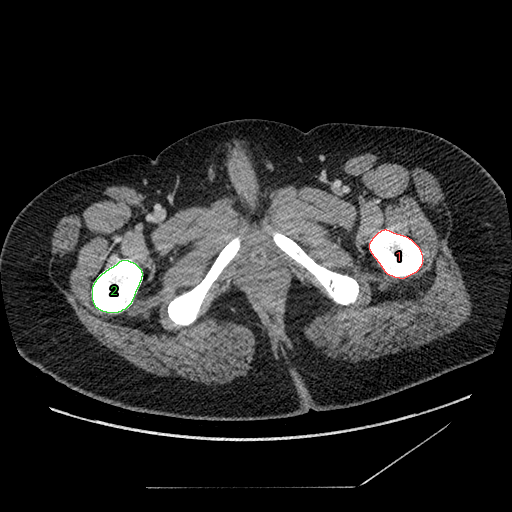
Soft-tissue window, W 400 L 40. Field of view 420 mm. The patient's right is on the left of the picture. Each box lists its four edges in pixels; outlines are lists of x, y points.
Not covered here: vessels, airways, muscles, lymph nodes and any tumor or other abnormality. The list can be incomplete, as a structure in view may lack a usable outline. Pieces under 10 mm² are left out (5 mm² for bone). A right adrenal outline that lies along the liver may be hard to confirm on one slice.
Axial CT image, 16-year-old boy, IV and oral contrast given.
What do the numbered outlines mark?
1: upper left femur
2: upper right femur
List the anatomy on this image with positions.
| Organ or tissue | Where |
|---|---|
| Upper right femur | left=92, top=260, right=142, bottom=312 |
| Upper left femur | left=369, top=229, right=423, bottom=278 |
| Remaining bones | outline (234, 239) (238, 240) (239, 247) (234, 256) (212, 282) (201, 302) (195, 318) (190, 323) (184, 325) (173, 321) (168, 314) (168, 306) (170, 303) (197, 286) (206, 276) (222, 250); outline (277, 234) (281, 234) (294, 242) (318, 265) (354, 280) (357, 283) (357, 295) (355, 299) (349, 303) (339, 303) (336, 301) (306, 267) (287, 254) (276, 244) (274, 238) |
| Body surface (skin) | outline (246, 119) (270, 120) (300, 130) (335, 122) (413, 128) (447, 140) (476, 160) (499, 186) (510, 221) (509, 296) (491, 351) (473, 363) (365, 405) (252, 423) (194, 421) (128, 411) (82, 395) (28, 362) (20, 353) (12, 332) (2, 295) (0, 272) (1, 243) (20, 211) (36, 195) (69, 174) (124, 156) (155, 156) (198, 130) |